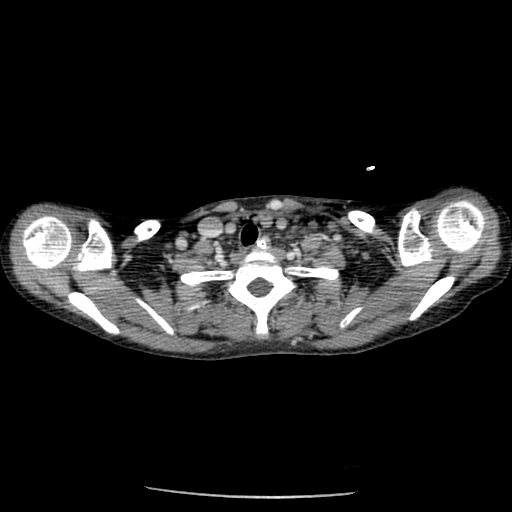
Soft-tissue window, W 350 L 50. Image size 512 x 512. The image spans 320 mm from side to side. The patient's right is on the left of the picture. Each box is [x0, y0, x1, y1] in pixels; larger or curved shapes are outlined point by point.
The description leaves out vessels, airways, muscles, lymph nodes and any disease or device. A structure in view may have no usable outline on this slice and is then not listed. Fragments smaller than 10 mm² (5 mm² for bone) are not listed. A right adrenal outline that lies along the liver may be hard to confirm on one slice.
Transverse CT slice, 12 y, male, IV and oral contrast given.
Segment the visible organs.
| Label | Position |
|---|---|
| Vertebral canal | outline 256,279 263,279 271,283 269,292 263,297 254,296 249,290 248,286 250,282 |
| Esophagus | [252, 235, 269, 252] |
| Bone | outline 45,217 58,220 67,229 70,236 70,246 67,254 58,263 46,268 37,266 29,259 24,245 24,232 35,221; outline 73,292 81,293 87,297 98,311 118,329 118,331 115,333 106,330 91,316 76,307 69,300 68,297; outline 92,220 98,223 109,240 111,246 111,264 109,267 80,270 77,266 82,260 78,258 78,255 82,252 82,247 90,236 89,225; outline 146,221 155,221 159,224 159,227 153,235 146,239 140,240 135,232 135,229 141,223; outline 138,300 148,305 162,318 171,328 172,333 166,331 138,302; outline 215,270 230,272 232,275 227,279 211,279 201,281 193,285 184,283 181,280 181,276 186,273 194,271; outline 248,264 256,264 258,266 267,265 271,267 275,265 278,266 283,276 293,285 293,287 267,312 267,330 265,333 256,332 258,321 256,313 246,304 234,297 229,291 229,288 236,279 238,270 with a hole 257,277 262,277 273,285 269,293 265,296 256,297 247,289 248,284; [246, 252, 273, 261]; outline 297,266 305,268 327,267 336,270 338,274 335,279 329,280 327,278 322,277 302,276 286,272 287,268 293,268; outline 356,308 360,308 359,311 348,323 344,321 342,326 342,321 349,313; outline 352,211 362,211 373,218 374,223 371,231 368,232 360,229 349,219 348,215; outline 413,211 417,212 419,215 417,228 419,232 427,239 426,240 429,244 427,248 430,250 430,258 428,260 421,261 412,265 404,265 400,257 398,245 399,236 404,217 408,213; outline 446,277 453,278 450,287 418,316 411,319 410,316 426,292 437,281; outline 456,202 465,202 470,204 479,211 483,218 480,236 477,241 469,248 462,251 449,247 443,241 438,231 438,220 442,211 447,205 |
| Body surface (skin) | outline 452,185 466,185 483,191 509,216 510,275 474,299 449,321 358,353 277,353 195,360 137,351 102,339 38,309 25,300 1,273 1,230 22,209 41,201 86,206 128,217 166,217 230,198 288,194 381,202 |